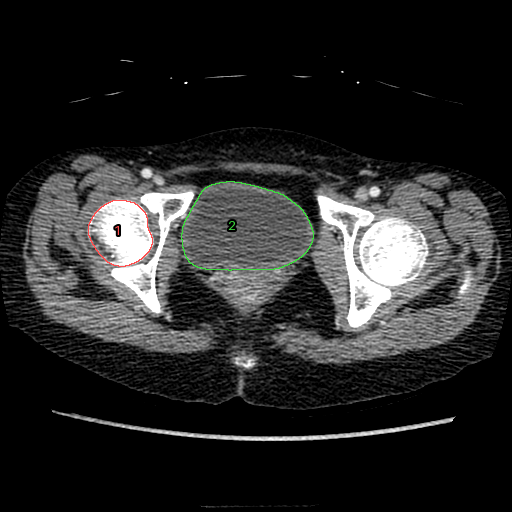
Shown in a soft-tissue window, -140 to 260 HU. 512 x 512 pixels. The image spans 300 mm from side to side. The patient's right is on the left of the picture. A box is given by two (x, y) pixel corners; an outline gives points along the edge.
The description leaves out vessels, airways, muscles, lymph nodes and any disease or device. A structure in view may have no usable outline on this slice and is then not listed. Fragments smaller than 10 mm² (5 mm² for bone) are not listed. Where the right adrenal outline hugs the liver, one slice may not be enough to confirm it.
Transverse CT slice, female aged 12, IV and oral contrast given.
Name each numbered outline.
1: head of the right femur
2: bladder
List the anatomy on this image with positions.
Head of the right femur: outline (112, 200) (126, 200) (137, 204) (146, 214) (147, 226) (152, 237) (149, 251) (138, 261) (125, 266) (107, 262) (95, 249) (88, 235) (88, 224) (94, 213); area 11.4 cm². The bladder is at outline (226, 181) (278, 192) (298, 205) (313, 231) (307, 251) (295, 261) (274, 269) (205, 269) (190, 263) (182, 247) (184, 221) (205, 187); area 32.6 cm². Rectum at (223, 280)-(272, 309); area 3.5 cm². Head of the left femur at outline (389, 218) (402, 219) (414, 225) (422, 234) (427, 250) (419, 272) (409, 281) (400, 284) (383, 284) (372, 279) (366, 273) (360, 256) (360, 247) (365, 233) (376, 223); area 12.3 cm². Remaining bones: outline (189, 191) (193, 196) (182, 214) (183, 217) (178, 216) (169, 223) (169, 229) (157, 262) (154, 286) (160, 311) (156, 313) (132, 289) (115, 279) (111, 275) (111, 271) (119, 267) (147, 264) (154, 257) (159, 245) (160, 228) (158, 220) (160, 215) (158, 212) (151, 212) (140, 201) (141, 197) (151, 192) (175, 194); outline (320, 196) (361, 208) (374, 216) (369, 224) (361, 225) (357, 229) (352, 253) (357, 268) (366, 277) (378, 284) (385, 285) (391, 295) (389, 299) (376, 308) (365, 323) (357, 327) (352, 327) (347, 319) (350, 307) (350, 285) (343, 250) (344, 235) (336, 225) (327, 223) (321, 216) (318, 200). The body surface (skin) is at outline (242, 126) (300, 132) (381, 160) (446, 166) (490, 184) (510, 211) (511, 272) (510, 299) (489, 354) (448, 379) (409, 393) (339, 407) (287, 411) (237, 400) (211, 405) (184, 403) (141, 393) (59, 357) (23, 333) (10, 320) (1, 299) (1, 211) (14, 185) (31, 168) (51, 156) (76, 148) (163, 145).